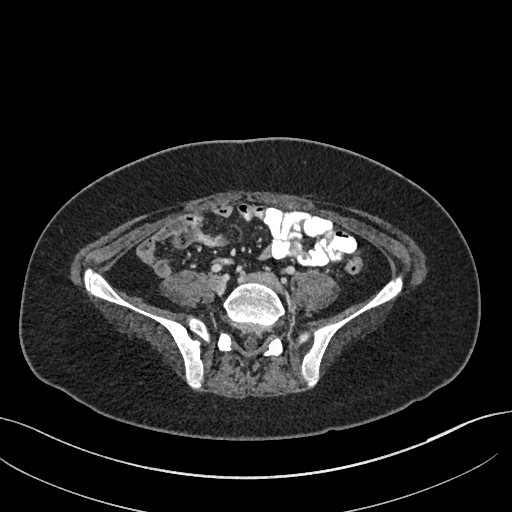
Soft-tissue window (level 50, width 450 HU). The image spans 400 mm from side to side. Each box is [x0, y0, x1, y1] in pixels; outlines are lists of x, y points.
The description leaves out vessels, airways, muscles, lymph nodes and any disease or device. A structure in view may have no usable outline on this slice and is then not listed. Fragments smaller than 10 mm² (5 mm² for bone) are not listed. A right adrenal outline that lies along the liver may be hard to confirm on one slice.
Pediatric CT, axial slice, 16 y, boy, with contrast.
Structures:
Small intestine at outline 190,213 203,215 204,224 200,229 205,235 213,237 220,233 224,235 229,242 224,246 209,247 195,241 183,249 178,249 172,245 173,235 166,239 157,239 155,241 153,255 166,260 171,269 171,272 166,277 159,277 149,264 137,256 136,247 179,217; [210, 257, 234, 264]; [213, 205, 232, 217]; outline 240,203 273,207 284,212 308,212 329,220 336,228 345,230 353,236 357,243 356,251 351,254 345,253 340,261 323,266 302,266 294,257 289,256 280,259 272,256 259,260 258,256 272,240 272,233 269,226 256,216 250,221 245,220 236,208. Large intestine at [344, 256, 362, 274]. Bones: outline 87,270 100,276 125,302 139,310 180,324 185,329 188,336 199,343 199,359 202,364 202,373 201,378 198,381 200,384 198,387 194,387 189,383 186,376 184,358 170,331 163,324 148,315 93,294 86,288 84,277; outline 191,319 198,320 203,324 209,334 206,340 191,328; [218, 333, 231, 350]; [224, 283, 284, 326]; [264, 338, 281, 355]; [298, 334, 307, 342]; outline 398,278 401,280 401,287 399,291 391,298 362,311 341,325 333,333 321,357 317,370 316,381 312,385 309,385 302,372 302,364 304,357 313,346 314,333 320,328 337,323 360,310 389,283 394,282. Skin surface at outline 253,138 301,138 350,150 404,176 443,207 467,244 479,282 479,328 463,368 424,399 378,421 313,437 280,441 212,441 157,433 109,419 44,382 24,356 18,324 30,257 54,215 89,184 155,152 193,142.